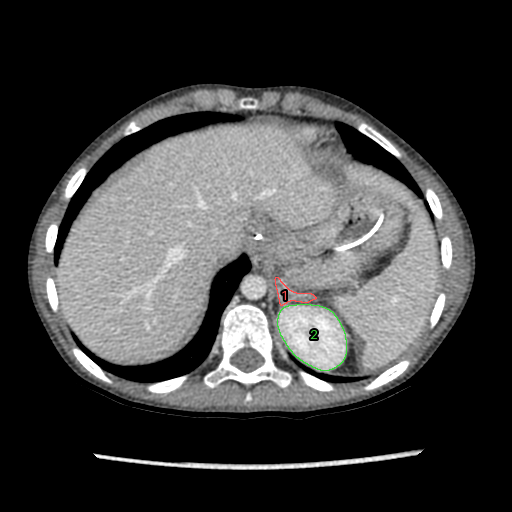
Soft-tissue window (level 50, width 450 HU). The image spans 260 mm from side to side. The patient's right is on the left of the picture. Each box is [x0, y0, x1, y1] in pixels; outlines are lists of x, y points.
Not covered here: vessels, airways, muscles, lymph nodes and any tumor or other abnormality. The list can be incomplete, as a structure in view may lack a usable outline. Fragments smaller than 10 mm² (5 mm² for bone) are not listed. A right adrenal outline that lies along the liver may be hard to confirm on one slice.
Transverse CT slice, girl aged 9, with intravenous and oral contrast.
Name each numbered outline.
1: left adrenal gland
2: left kidney
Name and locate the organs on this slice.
Right lung at outline 193,112 215,112 236,118 169,135 127,159 91,191 71,222 56,257 58,230 68,205 96,162 123,138 164,118; outline 243,254 251,266 241,278 221,313 217,333 208,354 192,370 160,381 134,381 106,370 86,353 86,350 97,358 118,366 144,366 173,356 198,332 208,309 210,291 216,275; about 19.4 cm² on this slice. The liver is at outline 238,124 270,124 283,128 309,165 341,193 333,211 322,221 296,228 285,228 273,215 253,211 237,250 211,270 197,315 177,343 155,355 126,363 112,361 96,353 68,324 58,292 60,259 76,220 101,192 135,167 154,146 200,130; outline 351,163 359,164 380,172 398,183 411,195 417,203 419,209 408,209 402,202 383,189 348,182 344,166; about 99.9 cm² on this slice. The spinal canal is at outline 243,347 250,347 260,354 261,362 255,369 246,371 238,368 234,364 232,360 233,354. Esophagus: outline 265,216 273,219 279,226 279,235 275,254 274,257 271,259 256,258 250,254 247,247 248,232 252,223 257,218; about 3.0 cm² on this slice. Left adrenal gland: outline 275,277 278,277 290,290 297,293 311,293 316,298 308,302 291,300 280,305 275,285; about 1.4 cm² on this slice. The stomach is at outline 355,188 381,192 403,207 404,224 399,239 347,285 323,289 289,286 280,276 276,262 282,232 297,232 325,223 341,205 346,192; about 21.3 cm² on this slice. Left kidney: outline 296,304 319,305 329,309 337,317 346,339 346,354 339,365 329,370 317,369 300,360 288,348 280,335 277,318 283,307; about 9.2 cm² on this slice. Heart: outline 302,121 319,122 332,126 335,129 338,136 338,142 336,147 332,150 315,150 309,149 299,144 294,135 294,127 298,122; about 2.9 cm² on this slice. Left lung: [317, 374, 348, 381]; outline 338,122 342,122 355,128 394,156 409,172 421,194 416,194 405,184 384,171 355,159 348,151 336,129 336,123; about 5.3 cm² on this slice. Spleen: outline 418,215 429,223 435,245 437,271 432,298 414,340 383,367 367,371 361,365 366,341 333,305 333,301 363,286 390,265 405,248 413,220; about 20.8 cm² on this slice. Skeleton at [45, 224, 57, 251]; [46, 278, 58, 310]; [65, 168, 85, 197]; outline 74,349 77,349 82,352 98,366 109,381 105,381 97,377 85,368 75,356 73,352; [123, 122, 139, 135]; [149, 377, 185, 393]; outline 241,305 253,306 265,316 271,338 271,361 277,370 290,376 289,383 285,387 272,379 244,383 228,378 220,381 216,387 210,387 205,383 206,376 214,371 223,359 222,334 226,315 230,310 with a hole 242,346 254,347 265,358 264,364 249,373 244,373 232,366 229,363 229,357; [236, 97, 257, 109]; [301, 372, 332, 391]; outline 362,124 365,124 386,139 396,149 399,155 395,155 370,136 362,132 359,129 359,127; outline 402,361 407,361 408,364 407,367 399,375 380,386 372,389 366,389 368,385 386,370; [426, 189, 442, 218]; [430, 294, 445, 326]; [441, 237, 452, 267]. Outer skin contour: outline 197,84 302,86 339,96 396,134 447,185 471,233 473,281 453,326 430,358 408,380 369,399 315,411 179,411 137,403 110,393 79,376 60,355 40,320 28,283 30,241 44,205 78,157 116,122 161,94.